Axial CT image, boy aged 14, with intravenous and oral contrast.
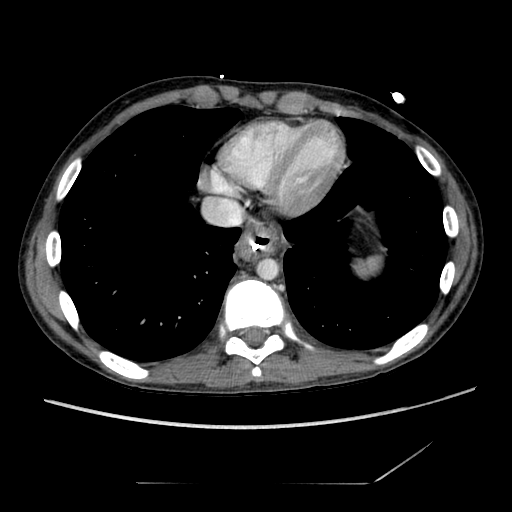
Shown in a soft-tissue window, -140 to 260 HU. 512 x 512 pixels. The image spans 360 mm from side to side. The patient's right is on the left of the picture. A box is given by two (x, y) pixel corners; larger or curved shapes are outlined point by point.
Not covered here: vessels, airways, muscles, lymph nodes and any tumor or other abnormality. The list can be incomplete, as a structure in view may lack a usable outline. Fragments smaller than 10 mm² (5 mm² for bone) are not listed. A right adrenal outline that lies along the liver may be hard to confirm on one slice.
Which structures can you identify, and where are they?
| Structure | Location |
|---|---|
| Spinal canal | (245, 326)-(265, 345) |
| Right lung | outline (165, 106) (196, 110) (234, 108) (240, 112) (239, 118) (205, 150) (196, 181) (183, 187) (185, 202) (205, 224) (237, 228) (239, 236) (232, 244) (231, 252) (235, 270) (227, 282) (219, 310) (207, 334) (182, 353) (142, 361) (109, 349) (86, 330) (62, 277) (60, 212) (95, 148) (133, 118) |
| Left lung | outline (340, 118) (372, 124) (400, 140) (413, 153) (437, 187) (445, 235) (445, 260) (439, 273) (437, 296) (429, 312) (398, 337) (363, 349) (338, 347) (315, 337) (292, 310) (284, 273) (284, 255) (296, 244) (286, 238) (284, 225) (313, 210) (354, 162) (350, 157) (348, 138) (338, 122) with a hole (357, 202) (378, 208) (384, 238) (390, 248) (386, 277) (370, 286) (355, 284) (347, 274) (341, 237) (347, 223) (344, 220) (339, 224) (334, 221) |
| Heart | outline (320, 118) (340, 132) (344, 159) (326, 193) (312, 208) (293, 217) (284, 217) (269, 207) (259, 189) (246, 190) (241, 198) (236, 198) (197, 187) (200, 170) (215, 165) (216, 154) (221, 147) (253, 122) (278, 119) (295, 127) |
| Esophagus | (236, 222)-(282, 264) |
| Spleen | (351, 253)-(384, 280) |
| Bones | (45, 232)-(60, 265); outline (75, 159) (79, 160) (79, 171) (67, 192) (61, 199) (58, 199) (56, 197) (56, 191) (60, 176) (68, 164); outline (61, 292) (67, 294) (73, 303) (77, 313) (78, 320) (77, 326) (75, 328) (67, 320) (61, 309) (59, 303) (59, 295); outline (102, 352) (109, 352) (134, 363) (147, 372) (146, 376) (143, 378) (129, 378) (114, 371) (100, 359) (100, 354); (226, 280)-(283, 330); outline (272, 335) (277, 335) (281, 340) (283, 346) (280, 349) (277, 349) (268, 354) (258, 364) (254, 363) (246, 357) (236, 353) (229, 354) (226, 351) (226, 344) (231, 337) (239, 338) (250, 349) (256, 350) (261, 348) (264, 345) (265, 341); (252, 367)-(260, 376); (285, 323)-(296, 339); outline (421, 325) (425, 325) (427, 329) (425, 335) (418, 343) (393, 359) (386, 361) (384, 363) (376, 362) (377, 359) (386, 355) (400, 338); outline (419, 145) (426, 147) (438, 163) (440, 170) (438, 174) (435, 175) (431, 173) (421, 163) (416, 153) (416, 146); (440, 262)-(454, 293); (443, 206)-(458, 236) |
| Skin surface | outline (179, 76) (217, 76) (250, 83) (307, 82) (352, 90) (393, 104) (449, 155) (477, 202) (483, 230) (483, 255) (479, 275) (467, 303) (428, 351) (395, 371) (339, 387) (314, 387) (265, 395) (178, 395) (144, 391) (108, 381) (70, 358) (45, 335) (22, 295) (18, 256) (26, 223) (48, 173) (70, 141) (107, 104) (138, 86) |